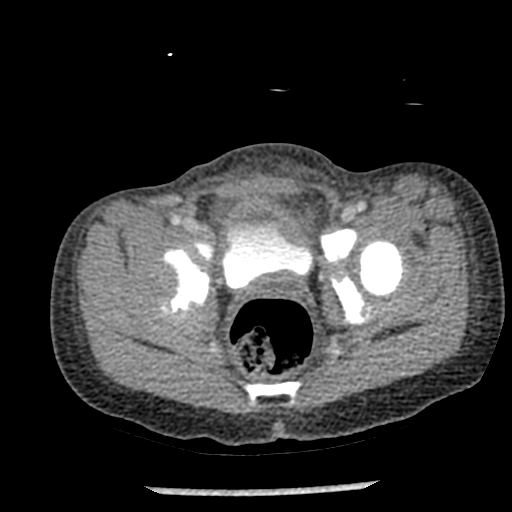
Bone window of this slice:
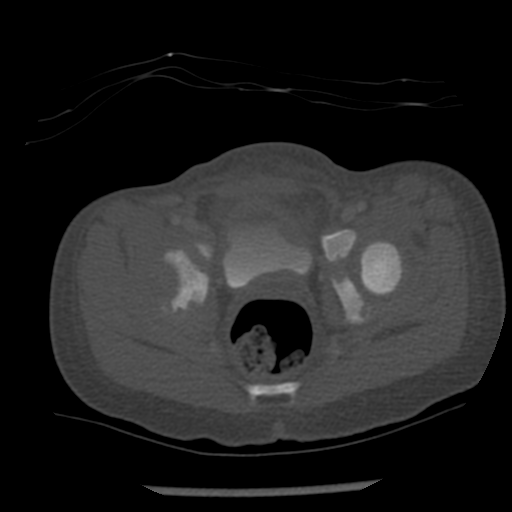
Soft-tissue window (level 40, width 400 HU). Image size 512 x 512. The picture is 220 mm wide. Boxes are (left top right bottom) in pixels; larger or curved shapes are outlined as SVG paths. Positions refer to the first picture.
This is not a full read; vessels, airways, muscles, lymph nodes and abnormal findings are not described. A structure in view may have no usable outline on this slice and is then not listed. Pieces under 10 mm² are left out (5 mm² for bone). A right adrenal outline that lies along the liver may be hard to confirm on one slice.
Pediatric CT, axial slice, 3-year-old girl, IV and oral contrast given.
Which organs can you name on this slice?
Rectum, urinary bladder and left proximal femur.
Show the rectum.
Outline M258 293L296 296L311 304L317 324L315 351L307 367L292 378L260 382L242 376L224 343L222 328L229 307L242 296Z.
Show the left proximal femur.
Outline M375 243L392 244L397 249L401 262V274L399 280L393 288L383 293L370 289L360 274L362 253L368 245Z.
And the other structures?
- Urinary bladder: outline M251 221L279 224L282 235L290 244L308 247L312 255L309 271L299 277L260 279L243 287H229L226 284L223 266L226 237L232 226Z
- Other bones: outline M171 250H182L191 262L196 265L201 272H204L207 275L209 279L208 289L204 300L200 304L190 301L187 309H182L179 307L175 311H172L171 301L178 292L177 288L179 286V279L178 273L174 266L164 259L165 254Z; (196 244 211 258); outline M285 382H297L299 384L292 396L288 393L269 395L261 394L257 395L252 399L246 388L248 385L254 384L273 385Z; outline M344 229L352 230L355 233L356 238L353 245L345 257L338 258L334 261H329L325 256L321 238L326 234H330Z; outline M345 277H347L353 283L363 301V305L361 307L359 314L364 320L359 323H352L346 319V312L332 283V279H334L337 282H340Z
- Outer skin contour: outline M261 143L304 146L356 170L408 161L430 162L454 170L472 184L493 222L507 305L488 361L471 385L409 418L354 435L242 447L160 435L106 415L75 393L59 368L50 331L54 263L72 221L88 205L108 194L165 182L226 152Z